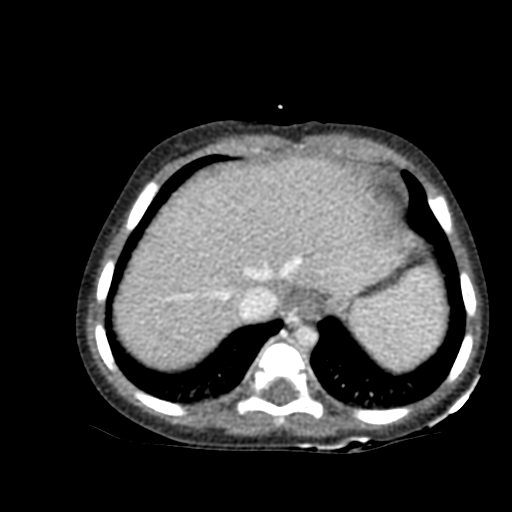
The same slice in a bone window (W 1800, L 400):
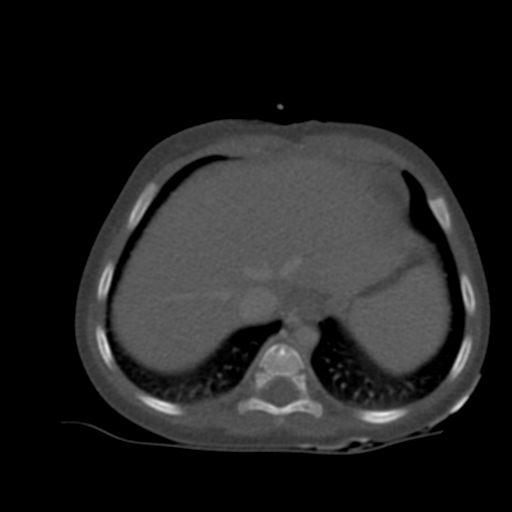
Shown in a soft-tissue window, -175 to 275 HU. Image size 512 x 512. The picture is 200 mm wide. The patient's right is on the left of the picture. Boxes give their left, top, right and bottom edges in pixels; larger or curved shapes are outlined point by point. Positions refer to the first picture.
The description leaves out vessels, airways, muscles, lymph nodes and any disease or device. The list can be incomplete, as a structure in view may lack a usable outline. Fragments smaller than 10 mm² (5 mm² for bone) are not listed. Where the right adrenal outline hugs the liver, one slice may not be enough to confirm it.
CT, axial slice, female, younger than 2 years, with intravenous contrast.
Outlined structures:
Right lung at outline (211, 155) (227, 159) (198, 170) (174, 191) (133, 250) (110, 305) (112, 329) (122, 346) (139, 362) (155, 370) (175, 372) (194, 366) (241, 326) (279, 319) (281, 327) (261, 347) (241, 381) (228, 392) (192, 402) (170, 401) (140, 389) (118, 366) (108, 339) (109, 295) (118, 258) (160, 188) (186, 164). Liver: outline (292, 158) (308, 158) (320, 163) (342, 186) (357, 209) (401, 246) (401, 259) (352, 295) (292, 286) (271, 316) (238, 324) (189, 365) (159, 367) (132, 353) (116, 328) (115, 308) (136, 249) (160, 211) (182, 190) (205, 176) (221, 170). Spinal canal: left=268, top=381, right=293, bottom=403. The esophagus is at outline (302, 291) (314, 292) (321, 296) (324, 304) (322, 311) (319, 314) (309, 318) (300, 318) (293, 315) (289, 304) (290, 299) (295, 293). Left lung: outline (329, 317) (338, 322) (361, 356) (376, 371) (379, 382) (365, 395) (359, 389) (347, 399) (331, 393) (322, 384) (312, 367) (312, 353) (321, 335) (319, 324); outline (406, 174) (410, 174) (421, 186) (427, 205) (445, 236) (455, 263) (464, 312) (463, 335) (449, 370) (434, 389) (416, 399) (408, 397) (407, 389) (412, 384) (407, 377) (428, 362) (443, 345) (450, 330) (452, 306) (446, 274) (436, 247) (411, 224) (410, 191) (405, 180). Heart at outline (357, 163) (381, 166) (398, 175) (407, 193) (405, 209) (398, 217) (385, 218) (373, 215) (356, 202) (347, 186) (346, 172) (351, 165). The spleen is at outline (428, 262) (437, 269) (445, 294) (445, 331) (437, 348) (420, 364) (407, 371) (393, 372) (381, 366) (352, 334) (348, 326) (349, 311) (355, 300) (381, 292) (406, 270). The bones are at left=95, top=325, right=113, bottom=369; left=97, top=261, right=113, bottom=300; left=127, top=183, right=157, bottom=229; left=136, top=393, right=183, bottom=415; outline (275, 344) (285, 344) (302, 357) (304, 368) (298, 372) (305, 374) (308, 396) (322, 407) (322, 413) (319, 417) (300, 411) (280, 416) (262, 410) (247, 410) (243, 413) (238, 410) (239, 403) (249, 398) (248, 390) (255, 382) (256, 372) (264, 370) (257, 361) (267, 347) (270, 348) with a hole (278, 376) (289, 379) (300, 391) (300, 396) (296, 400) (281, 407) (266, 402) (262, 398) (263, 389); left=356, top=409, right=407, bottom=424; left=429, top=197, right=450, bottom=232; left=450, top=335, right=472, bottom=380; left=461, top=273, right=475, bottom=315. Skin surface: outline (228, 119) (280, 124) (314, 120) (381, 128) (421, 149) (451, 188) (473, 235) (485, 276) (490, 310) (488, 341) (479, 375) (471, 387) (442, 417) (415, 437) (368, 451) (342, 449) (329, 454) (191, 449) (181, 447) (120, 414) (91, 382) (76, 344) (75, 308) (84, 267) (102, 224) (137, 164) (155, 145) (187, 128).